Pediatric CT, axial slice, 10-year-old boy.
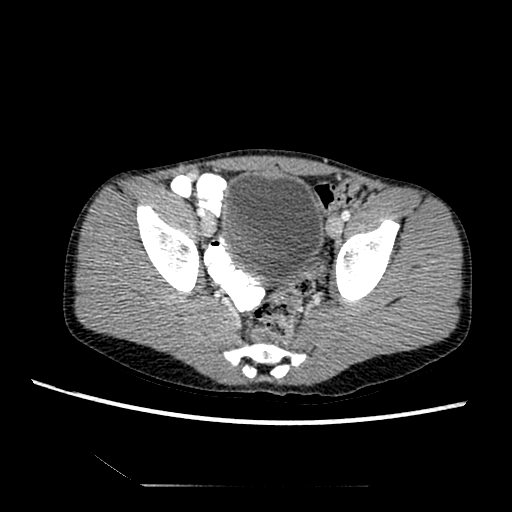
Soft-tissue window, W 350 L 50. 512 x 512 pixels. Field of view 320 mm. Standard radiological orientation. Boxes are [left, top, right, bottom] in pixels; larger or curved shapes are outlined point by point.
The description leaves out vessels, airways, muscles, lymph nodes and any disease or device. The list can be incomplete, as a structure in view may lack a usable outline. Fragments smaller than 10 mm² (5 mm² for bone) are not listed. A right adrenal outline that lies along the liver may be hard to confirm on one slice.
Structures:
[{"structure": "small intestine", "location": ["outline 195,168 198,168 205,173 215,174 226,181 218,217 216,217 209,208 184,198 174,191 169,185 175,176 185,174", "outline 219,229 221,230 225,248 234,262 244,273 260,282 266,289 263,297 244,313 239,312 231,299 210,275 203,261 203,251"], "area": "about 15.5 cm² on this slice"},
{"structure": "urinary bladder", "location": ["outline 243,174 275,174 298,179 308,186 319,209 323,228 321,245 299,273 282,283 267,283 245,271 226,243 223,225 226,189 233,178"], "area": "about 34.9 cm² on this slice"},
{"structure": "rectum", "location": ["[250, 298, 296, 345]"], "area": "about 7.1 cm² on this slice"},
{"structure": "large intestine", "location": ["outline 326,247 330,253 327,273 316,281 313,291 302,303 301,311 290,299 282,296 269,295 274,289 298,277", "[311, 177, 361, 214]"], "area": "about 9.8 cm² on this slice"},
{"structure": "skeleton", "location": ["outline 146,205 163,222 183,232 196,247 198,274 194,286 188,292 178,290 165,280 149,258 143,245 137,221 138,207", "outline 255,344 273,345 291,354 301,354 305,355 305,357 300,363 297,365 293,365 292,357 290,355 284,355 279,360 273,362 257,361 248,355 243,355 234,365 224,355 225,352 237,350 245,346 250,347", "[243, 366, 256, 377]", "[271, 365, 289, 378]", "outline 385,219 389,219 399,226 385,270 367,294 357,300 347,300 342,297 336,282 335,266 339,251 352,236 377,229"]},
{"structure": "outer skin contour", "location": ["outline 250,148 291,150 322,156 373,174 410,182 440,198 461,222 471,256 471,318 458,347 440,360 399,379 340,397 314,397 220,393 174,385 124,367 78,341 68,329 63,313 64,266 72,229 89,198 106,181 123,172"]}]